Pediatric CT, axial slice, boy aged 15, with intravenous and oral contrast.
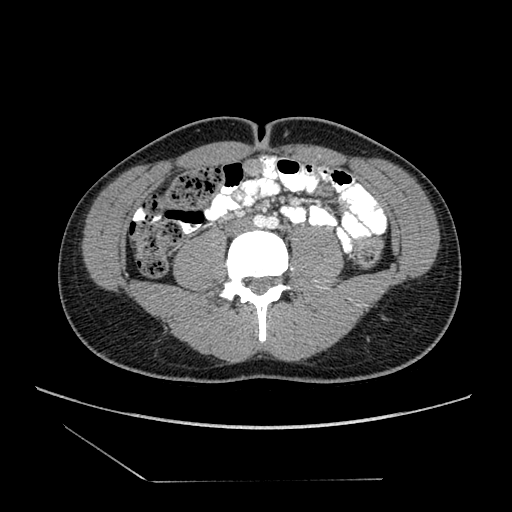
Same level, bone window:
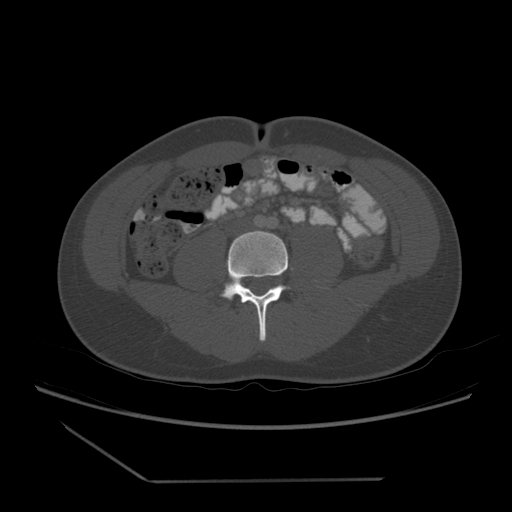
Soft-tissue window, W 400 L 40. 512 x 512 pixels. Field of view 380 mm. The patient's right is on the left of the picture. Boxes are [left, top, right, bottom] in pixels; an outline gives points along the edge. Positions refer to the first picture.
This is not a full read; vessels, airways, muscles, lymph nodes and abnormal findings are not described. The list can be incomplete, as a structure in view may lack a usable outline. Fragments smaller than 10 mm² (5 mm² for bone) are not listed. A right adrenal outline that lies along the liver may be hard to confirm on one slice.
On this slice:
Large intestine: outline 211,166 219,166 224,179 203,212 205,225 170,253 169,269 163,277 143,277 128,239 128,226 135,211 149,194 155,190 163,192 181,173; [353, 237, 384, 270]
Small intestine: outline 260,153 273,153 315,166 345,170 382,207 388,221 386,229 378,234 356,237 347,255 330,225 296,224 283,216 279,208 284,205 315,205 333,211 329,203 297,192 278,193 257,201 247,209 208,221 205,210 225,182 221,165
Skeleton: outline 253,232 277,236 287,251 287,267 280,274 260,277 250,275 241,280 241,283 256,295 261,295 275,286 283,287 278,298 269,303 266,308 265,338 263,340 259,337 255,306 248,301 243,302 237,295 231,298 223,295 226,285 232,280 226,264 228,251 237,238
Outer skin contour: outline 219,116 242,118 258,125 294,116 335,122 390,149 430,181 445,202 455,227 461,282 457,304 447,328 423,357 393,373 348,383 304,383 286,379 196,383 157,379 120,369 97,356 80,340 66,317 58,287 60,247 77,204 94,183 140,148 181,126